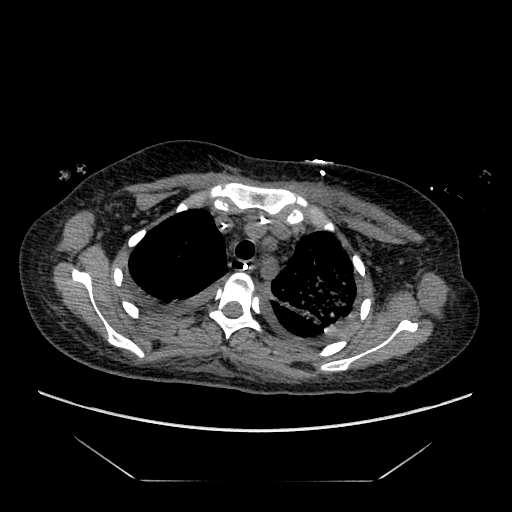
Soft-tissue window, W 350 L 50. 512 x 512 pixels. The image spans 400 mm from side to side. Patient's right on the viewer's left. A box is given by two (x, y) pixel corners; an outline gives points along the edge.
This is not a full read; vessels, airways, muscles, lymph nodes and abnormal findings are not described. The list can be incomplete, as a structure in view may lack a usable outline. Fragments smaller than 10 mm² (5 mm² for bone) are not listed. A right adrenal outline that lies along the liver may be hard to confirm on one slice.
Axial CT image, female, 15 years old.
On this slice:
- Right lung: outline (192, 209) (205, 210) (213, 218) (225, 242) (227, 270) (193, 295) (168, 301) (159, 299) (133, 279) (128, 260) (151, 229) (180, 212)
- Vertebral canal: (223, 301)-(241, 317)
- Esophagus: (229, 257)-(257, 272)
- Left lung: outline (316, 230) (335, 234) (345, 247) (353, 265) (357, 289) (352, 309) (346, 316) (327, 326) (318, 336) (302, 338) (285, 330) (277, 321) (270, 305) (270, 284) (286, 247) (301, 235)
- Bone: outline (74, 270) (84, 272) (89, 275) (91, 279) (92, 302) (96, 305) (96, 307) (102, 315) (101, 316) (106, 321) (107, 324) (115, 332) (128, 339) (138, 347) (142, 352) (141, 356) (130, 349) (114, 345) (109, 341) (106, 326) (89, 303) (87, 297) (87, 294) (89, 293) (88, 289) (81, 282) (76, 281) (72, 277) (72, 272); (114, 269)-(121, 285); (123, 302)-(137, 317); (129, 231)-(144, 245); (178, 204)-(185, 210); outline (238, 273) (243, 273) (248, 276) (253, 285) (251, 297) (257, 299) (258, 311) (251, 308) (250, 315) (251, 318) (257, 323) (258, 328) (255, 329) (245, 326) (233, 331) (229, 336) (226, 336) (222, 327) (210, 316) (210, 314) (219, 310) (224, 316) (230, 319) (235, 319) (242, 315) (242, 306) (238, 301) (232, 300) (220, 307) (220, 300) (217, 297) (218, 291) (222, 290) (228, 280) (233, 275) with a hole (236, 278) (243, 279) (247, 283) (248, 287) (245, 289) (236, 284) (234, 282); outline (228, 184) (240, 184) (244, 186) (272, 190) (286, 190) (296, 198) (302, 198) (305, 201) (305, 204) (303, 205) (297, 201) (294, 201) (292, 203) (286, 204) (275, 213) (271, 213) (260, 207) (242, 208) (227, 196) (216, 196) (212, 194) (212, 190) (215, 187) (218, 186) (223, 189); (215, 200)-(226, 209); (288, 211)-(302, 223); outline (403, 320) (408, 320) (416, 324) (416, 329) (414, 331) (405, 329) (400, 330) (394, 335) (389, 344) (379, 347) (375, 351) (371, 351) (365, 355) (362, 355) (354, 359) (344, 369) (322, 368) (325, 364) (338, 360) (352, 358) (358, 354) (362, 354) (384, 343) (395, 332) (397, 327); (322, 342)-(344, 355); (326, 224)-(332, 229); (353, 256)-(363, 273); (360, 300)-(369, 318)
- Body surface (skin): outline (174, 140) (208, 142) (268, 160) (321, 160) (342, 164) (389, 176) (424, 194) (451, 223) (457, 237) (461, 268) (477, 296) (479, 317) (467, 345) (444, 367) (410, 385) (386, 393) (346, 395) (258, 394) (191, 383) (129, 379) (92, 369) (63, 354) (41, 333) (24, 299) (19, 267) (24, 236) (38, 217) (70, 192) (81, 174) (100, 170) (154, 144)